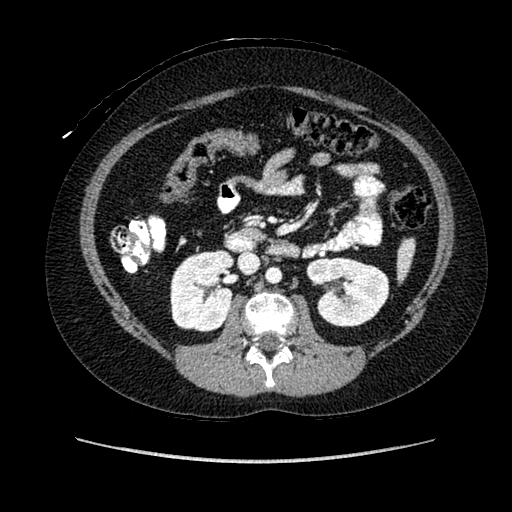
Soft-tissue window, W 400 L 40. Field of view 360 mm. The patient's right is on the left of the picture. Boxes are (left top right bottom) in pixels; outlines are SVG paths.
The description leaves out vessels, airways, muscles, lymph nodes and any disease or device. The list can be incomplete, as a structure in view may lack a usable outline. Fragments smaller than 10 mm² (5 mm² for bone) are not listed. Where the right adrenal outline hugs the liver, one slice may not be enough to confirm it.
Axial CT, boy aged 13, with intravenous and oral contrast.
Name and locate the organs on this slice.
Spinal canal at (258 333 280 350). The spleen is at (397 236 416 283); about 3.3 cm² on this slice. Pancreas: (242 227 265 241); about 1.1 cm² on this slice. The duodenum is at (223 233 255 252); (266 243 300 257); about 4.4 cm² on this slice. Small intestine: (146 214 165 247); outline M296 142L300 144L299 155L293 161L282 165L278 170L284 175L286 181L300 170L305 169L309 184L307 197L258 193L250 185L240 183L236 187L241 199V205L229 213L223 215L219 213L215 206V199L224 180L240 175L256 178L261 173L268 157L275 150Z; outline M367 157L378 160L384 166L387 182V193L382 201L384 223L382 243L374 248L358 246L323 251L308 258L302 257L304 244L319 242L332 236L356 214L357 205L352 193L356 176L345 172V161L348 158L355 160Z; (312 150 332 166); about 36.1 cm² on this slice. The large intestine is at (109 217 152 273); outline M219 127H236L253 132L257 139V148L248 159H241L220 151L212 165L203 164L199 168L198 181L185 199L167 205L160 203L158 197L174 159L193 138Z; outline M294 107L333 112L338 116L350 118L354 122H367L378 133L379 145L370 153L357 157L341 156L321 147H313L306 140L293 134L286 126V112Z; (388 184 434 231); about 49.4 cm² on this slice. Right kidney: outline M216 250L227 252L232 263L220 272V278L216 283L203 288V297L205 299L222 288H228L231 291L225 320L219 327L208 331L179 327L172 318V277L177 268L190 256Z; about 19.2 cm² on this slice. Left kidney: outline M330 257H346L370 264L381 270L388 279L389 292L384 304L370 318L358 325H335L323 318L317 309L318 300L328 288L313 282L306 274V267L313 260Z; about 21.1 cm² on this slice. Skeleton: (246 293 292 333); outline M252 346L256 348L265 358L266 362L270 365L271 375L274 382L272 386H267L265 383V370L258 363H250L246 358Z; outline M284 347H287L291 353V358L287 362H280L273 365L272 364L274 357Z. Outer skin contour at outline M243 44L314 48L375 72L399 89L431 121L455 153L471 183L481 212L487 248V282L479 316L455 356L429 380L397 399L335 417L264 411L218 420L169 413L136 403L102 383L75 357L56 327L46 292V242L58 192L75 158L109 114L144 80L190 56Z.